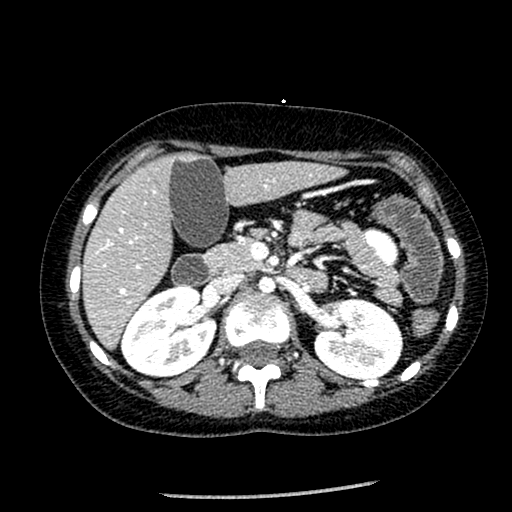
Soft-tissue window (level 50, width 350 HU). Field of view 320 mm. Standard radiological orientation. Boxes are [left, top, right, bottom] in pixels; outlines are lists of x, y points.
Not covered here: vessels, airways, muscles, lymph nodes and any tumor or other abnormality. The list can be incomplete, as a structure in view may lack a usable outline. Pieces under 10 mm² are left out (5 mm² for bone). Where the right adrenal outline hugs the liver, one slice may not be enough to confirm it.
Axial CT, 12-year-old girl, IV and oral contrast given.
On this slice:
Spinal canal: [239, 339, 279, 368]
Liver: outline 182,151 198,154 192,158 174,157 167,172 165,199 172,238 167,266 126,322 115,347 108,350 94,331 84,304 82,266 90,234 110,197 135,169 154,158; outline 298,160 339,166 347,171 334,179 291,193 239,207 231,206 225,178 227,168 245,164
Gallbladder: outline 203,156 211,158 221,171 228,214 220,238 207,247 197,247 183,239 172,222 167,185 171,165 176,158 192,160
Pancreas: outline 253,228 270,229 262,239 255,239 249,246 252,259 262,262 263,265 260,268 251,271 236,271 214,275 211,264 204,253 211,247 221,243 235,242 242,245 245,242 245,238 249,234 250,230
Duodenum: [171, 253, 211, 285]
Small intestine: [285, 266, 328, 292]; outline 299,209 311,210 331,220 349,220 359,226 371,226 386,232 391,237 399,257 395,267 401,292 401,307 396,307 371,293 377,286 376,281 364,274 338,243 328,241 290,247 287,244 288,234 293,213
Large intestine: outline 391,193 408,196 421,205 435,231 444,259 439,288 434,299 427,305 439,313 439,321 429,333 418,338 411,331 411,313 415,308 425,306 411,299 400,279 399,269 406,262 406,255 400,247 398,237 371,215 372,204
Right kidney: outline 182,286 197,290 200,298 179,326 190,326 204,320 216,322 207,352 191,368 176,375 160,377 137,371 122,354 124,330 145,301 159,292
Left kidney: outline 351,298 378,305 393,318 401,331 402,348 399,357 392,368 380,377 348,377 329,368 314,351 314,340 319,332 345,332 342,321 322,305
Bones: [70, 267, 80, 292]; [83, 204, 96, 223]; [90, 342, 109, 364]; outline 252,295 270,296 281,306 289,325 289,332 284,340 270,342 257,338 242,345 234,345 230,342 225,327 230,309 236,300; outline 268,364 273,364 277,366 280,370 280,375 276,378 270,378 266,382 263,406 259,408 256,407 255,388 253,384 249,380 242,381 238,379 237,376 240,369 245,365 250,365 253,368 260,370; [363, 379, 377, 386]; [401, 362, 419, 380]; [446, 306, 457, 330]; [447, 238, 459, 257]
Skin surface: outline 209,102 291,104 345,110 377,118 414,140 458,190 475,221 485,253 485,314 475,342 463,362 420,408 380,427 344,435 249,433 226,437 179,437 141,431 111,420 93,407 69,379 52,351 40,310 42,253 58,207 82,172 126,132 166,110